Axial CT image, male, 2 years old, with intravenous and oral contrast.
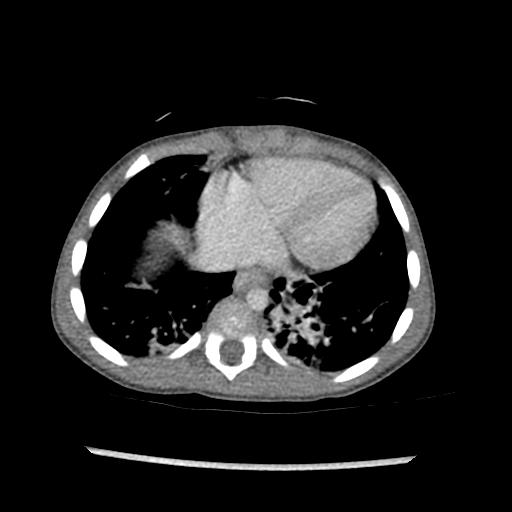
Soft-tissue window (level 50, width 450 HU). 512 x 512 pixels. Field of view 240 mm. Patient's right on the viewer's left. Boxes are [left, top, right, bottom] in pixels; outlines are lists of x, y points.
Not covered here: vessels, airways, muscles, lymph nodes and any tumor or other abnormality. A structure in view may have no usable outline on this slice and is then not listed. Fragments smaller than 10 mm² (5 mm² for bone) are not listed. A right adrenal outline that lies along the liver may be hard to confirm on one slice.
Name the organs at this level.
Right lung, liver, heart, spinal canal, esophagus and left lung.
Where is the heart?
Outline 266,154 339,162 356,169 368,180 376,200 375,220 367,240 352,257 328,269 293,274 257,266 215,271 194,266 192,252 196,242 199,203 209,178 224,164.
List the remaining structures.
Right lung: outline 173,156 199,156 203,159 192,164 204,174 203,184 195,197 193,220 187,223 171,212 151,219 128,262 123,287 157,294 164,278 179,268 183,272 202,274 231,273 231,290 215,300 206,300 205,316 199,327 191,332 184,325 188,320 186,317 176,318 166,308 171,320 170,329 153,325 142,347 125,353 99,335 88,317 82,290 88,244 121,189 143,170
Liver: [134, 218, 190, 277]
Spinal canal: [219, 337, 244, 358]
Esophagus: [234, 270, 257, 291]
Left lung: outline 379,192 387,199 403,239 407,275 405,302 388,337 374,351 352,363 338,359 330,361 324,351 338,337 336,333 328,332 332,326 347,323 349,331 356,334 359,326 368,324 367,330 371,333 374,331 374,315 390,302 383,299 360,319 339,313 326,315 334,308 326,299 329,294 326,289 334,282 328,275 364,251 380,226 384,206
Bones: [70, 288, 84, 320]; [71, 241, 86, 273]; [89, 194, 109, 225]; [90, 337, 125, 365]; [126, 154, 149, 176]; [171, 333, 200, 357]; outline 211,333 217,334 222,337 218,349 219,361 222,364 230,367 238,366 242,362 242,356 245,351 244,343 242,340 246,336 252,336 255,338 255,357 251,364 242,369 231,379 229,379 225,374 210,362 205,352 206,342 208,336; [262, 338, 284, 364]; [335, 358, 377, 381]; [382, 185, 408, 230]; [393, 309, 412, 341]; [407, 251, 420, 286]
Skin surface: outline 250,124 290,125 342,138 369,151 388,169 411,205 431,273 434,318 427,339 413,357 376,383 346,396 312,402 244,403 193,395 156,395 115,383 78,358 61,340 52,320 51,296 56,267 78,213 106,172 136,147 171,134